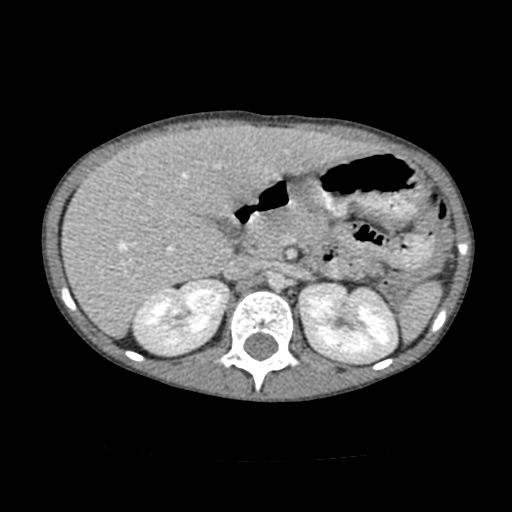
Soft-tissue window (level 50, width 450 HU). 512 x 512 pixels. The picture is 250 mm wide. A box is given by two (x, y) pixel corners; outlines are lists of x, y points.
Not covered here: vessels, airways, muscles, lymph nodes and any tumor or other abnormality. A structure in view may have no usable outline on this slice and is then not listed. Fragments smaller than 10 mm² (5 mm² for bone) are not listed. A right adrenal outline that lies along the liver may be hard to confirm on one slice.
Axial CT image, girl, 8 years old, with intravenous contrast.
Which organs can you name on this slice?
Spinal canal, liver, gallbladder, spleen, stomach, pancreas, duodenum, small intestine, large intestine, right kidney and left kidney.
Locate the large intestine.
Outline (435, 192) (442, 194) (449, 205) (454, 232) (452, 248) (442, 269) (437, 274) (428, 275) (416, 282) (404, 298) (394, 306) (379, 292) (379, 283) (388, 272) (416, 270) (431, 258) (435, 248) (436, 236) (431, 230) (417, 227) (415, 221) (427, 209); about 6.9 cm² on this slice.
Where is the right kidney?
Outline (199, 279) (218, 280) (229, 292) (223, 315) (212, 336) (190, 351) (171, 356) (154, 353) (143, 347) (133, 332) (134, 318) (142, 302) (163, 288) (178, 288); about 13.0 cm² on this slice.
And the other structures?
Spinal canal: outline (257, 334) (264, 334) (274, 339) (276, 348) (271, 355) (264, 358) (257, 358) (249, 355) (246, 352) (245, 343) (247, 339)
Liver: outline (222, 126) (311, 131) (377, 148) (303, 171) (279, 175) (242, 201) (202, 215) (205, 222) (227, 236) (233, 246) (233, 255) (215, 273) (172, 281) (144, 295) (125, 334) (117, 339) (113, 337) (84, 311) (64, 268) (62, 226) (74, 193) (99, 165) (136, 144) (164, 134); about 72.5 cm² on this slice
Gallbladder: outline (217, 213) (224, 214) (246, 232) (245, 236) (241, 241) (237, 243) (234, 242) (221, 227) (209, 221) (206, 218) (211, 214); about 1.3 cm² on this slice
Spleen: outline (428, 279) (434, 279) (439, 282) (441, 286) (441, 296) (437, 306) (417, 336) (409, 341) (405, 341) (402, 336) (398, 318) (399, 309) (415, 288) (420, 283); about 4.0 cm² on this slice
Stomach: outline (373, 152) (398, 154) (424, 174) (429, 198) (426, 205) (409, 219) (385, 222) (353, 212) (343, 220) (334, 220) (321, 211) (303, 206) (275, 208) (262, 213) (253, 201) (263, 188) (280, 178) (298, 178); about 19.6 cm² on this slice
Pancreas: outline (290, 208) (304, 210) (319, 218) (325, 225) (326, 240) (322, 244) (288, 241) (283, 247) (279, 258) (270, 257) (258, 246) (257, 225) (267, 214); about 5.8 cm² on this slice
Duodenum: outline (248, 200) (253, 204) (259, 214) (255, 224) (251, 228) (239, 223) (229, 213) (229, 210); about 1.3 cm² on this slice
Small intestine: outline (353, 219) (365, 220) (390, 234) (430, 232) (434, 237) (433, 249) (428, 258) (416, 267) (382, 268) (361, 281) (331, 278) (310, 271) (301, 261) (303, 252) (308, 248) (326, 245) (329, 242) (329, 226); about 12.9 cm² on this slice
Left kidney: outline (328, 282) (337, 283) (348, 292) (364, 286) (383, 300) (395, 320) (398, 333) (397, 345) (390, 353) (368, 363) (349, 363) (323, 355) (311, 346) (302, 324) (299, 294) (310, 284); about 15.2 cm² on this slice
Skeleton: (62, 288)-(75, 309); (126, 351)-(142, 361); outline (264, 291) (279, 296) (287, 303) (292, 320) (287, 350) (296, 362) (288, 363) (280, 369) (270, 370) (257, 388) (250, 372) (233, 363) (227, 366) (220, 359) (232, 348) (230, 326) (236, 307) (249, 294) with a hole (259, 330) (271, 334) (279, 345) (279, 349) (274, 354) (262, 361) (250, 357) (243, 349) (244, 340); (373, 359)-(391, 369); (432, 311)-(445, 330)
Outer skin contour: outline (213, 110) (350, 120) (402, 138) (425, 150) (443, 165) (455, 182) (469, 215) (474, 255) (461, 305) (444, 336) (425, 357) (403, 371) (347, 393) (306, 401) (258, 402) (189, 391) (139, 375) (111, 362) (77, 334) (54, 301) (42, 259) (42, 222) (56, 185) (81, 156) (115, 136) (163, 118)